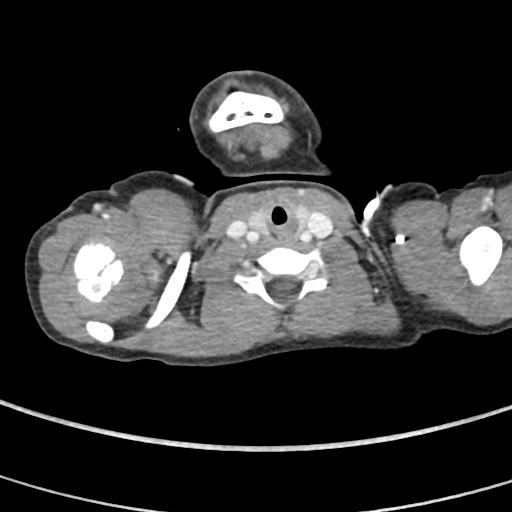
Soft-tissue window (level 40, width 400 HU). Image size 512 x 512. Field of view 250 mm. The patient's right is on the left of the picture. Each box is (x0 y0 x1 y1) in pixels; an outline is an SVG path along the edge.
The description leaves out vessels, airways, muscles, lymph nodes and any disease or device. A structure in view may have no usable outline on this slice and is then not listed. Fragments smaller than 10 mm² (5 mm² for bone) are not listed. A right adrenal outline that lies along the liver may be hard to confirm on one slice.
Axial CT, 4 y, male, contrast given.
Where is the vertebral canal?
Outline M278 275L292 276L299 280L300 282L299 292L290 301L280 302L275 300L269 294L266 288L268 282Z.
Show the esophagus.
At (277 231 296 243).
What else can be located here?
Bone: outline M90 244H102L107 246L113 252V260H118L122 268V274L119 280L110 286L109 290L99 301L90 300L78 290L79 279L74 270V263L80 249Z; (87 322 112 341); outline M184 253H187L189 255V264L187 267V272L183 285L177 299L165 317L158 324L149 327L147 324L156 310L160 298L177 266L180 257Z; outline M234 92H244L271 98L279 105L282 118L274 123L255 121L220 131H214L210 126V119L225 99Z; outline M259 272L262 276L261 281L263 287L271 299V303L266 301L256 293L248 292L235 280L236 276L254 277Z; outline M275 248H288L301 254H308L316 250L319 254L322 263L320 264L315 260H311L300 272L295 274L271 273L258 260L263 255Z; (300 278 325 296); outline M481 226H486L492 229L500 237L501 254L495 267L485 281L480 284H475L471 280L467 268L462 263L460 258V248L464 239L476 228Z
Body surface (skin): outline M240 70L276 76L304 98L319 124L325 174L355 204L365 203L394 184L419 182L449 188L486 174L510 170V329L490 334L438 331L398 349L300 350L209 367L111 360L76 351L50 338L33 313L25 283V256L34 233L78 197L141 172L165 171L177 174L200 188L216 187L221 182L220 175L202 155L192 137L190 111L197 95L208 83L223 74Z